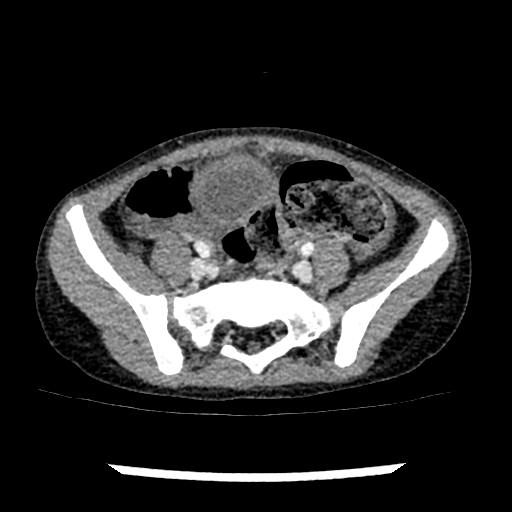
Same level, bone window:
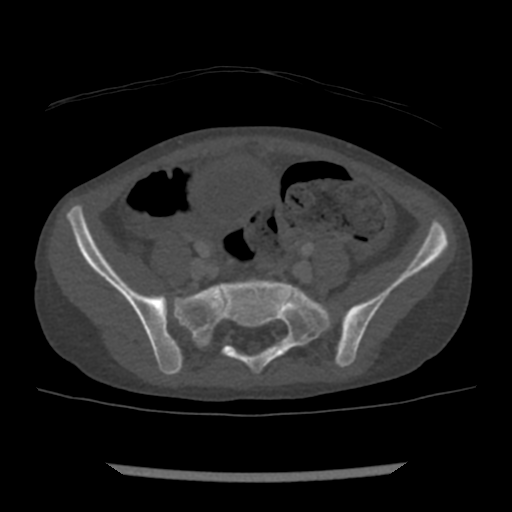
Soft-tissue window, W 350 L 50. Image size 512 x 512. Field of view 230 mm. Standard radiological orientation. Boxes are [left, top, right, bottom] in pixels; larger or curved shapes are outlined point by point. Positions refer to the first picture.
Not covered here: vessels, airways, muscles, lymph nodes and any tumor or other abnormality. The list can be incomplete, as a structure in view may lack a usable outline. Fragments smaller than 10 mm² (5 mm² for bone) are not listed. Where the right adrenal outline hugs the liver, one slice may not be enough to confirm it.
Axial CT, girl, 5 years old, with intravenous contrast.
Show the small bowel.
At [353, 253, 369, 263].
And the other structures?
- Large bowel: outline 185,164 193,164 199,171 195,189 200,226 198,236 189,232 168,230 159,237 150,239 130,233 118,214 118,205 125,192 133,183 154,170; outline 316,159 344,164 387,194 395,211 395,228 391,241 380,254 372,258 366,253 352,251 337,238 304,241 291,264 276,273 248,269 224,255 219,248 220,238 241,225 272,196 284,169 296,162
- Bladder: outline 234,157 246,158 263,165 272,176 274,189 261,205 238,224 227,228 217,227 206,219 200,209 198,186 205,172 212,165
- Bone: outline 75,205 81,206 97,247 121,279 140,294 163,295 166,299 166,329 176,342 182,356 178,372 166,374 160,370 145,330 133,308 84,259 66,217 67,212; outline 251,279 286,283 322,305 329,314 330,322 317,337 291,347 258,373 242,361 224,355 221,350 230,345 249,356 258,354 288,334 288,326 281,319 247,326 223,318 213,327 209,342 199,346 192,333 173,314 175,298 185,299 221,283; outline 433,220 440,223 445,230 448,240 447,247 433,262 390,291 368,322 354,360 341,367 335,362 335,357 344,314 352,306 383,291 406,269 428,234
- Body surface (skin): outline 252,126 296,128 354,145 411,174 452,205 467,233 471,277 467,304 451,337 427,360 399,376 296,399 196,401 148,395 108,385 79,369 48,340 36,308 36,253 43,228 54,208 74,189 164,141 199,130